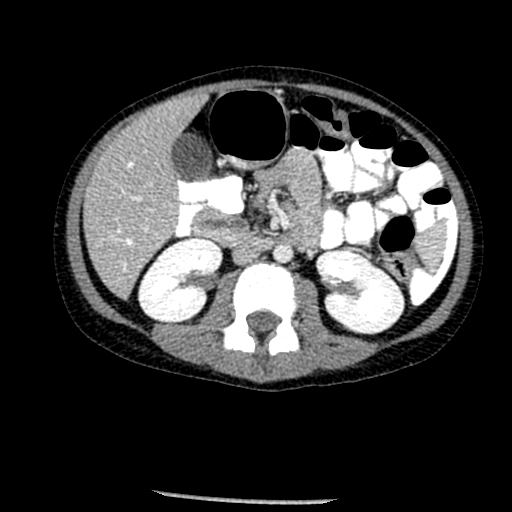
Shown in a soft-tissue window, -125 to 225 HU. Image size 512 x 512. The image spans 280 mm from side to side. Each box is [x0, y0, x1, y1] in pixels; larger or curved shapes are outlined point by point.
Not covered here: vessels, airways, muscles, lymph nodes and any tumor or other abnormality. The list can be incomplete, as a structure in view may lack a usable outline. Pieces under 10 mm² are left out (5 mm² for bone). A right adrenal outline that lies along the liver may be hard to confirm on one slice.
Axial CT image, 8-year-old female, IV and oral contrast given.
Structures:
[{"structure": "liver", "location": ["outline 201,93 207,94 206,99 170,148 179,197 175,226 143,264 124,299 102,281 88,248 84,228 86,184 103,150 130,121 160,104"]},
{"structure": "gallbladder", "location": ["[171, 132, 211, 180]"]},
{"structure": "spleen", "location": ["[412, 217, 446, 274]"]},
{"structure": "stomach", "location": ["outline 242,89 257,89 273,94 280,101 286,116 286,139 280,154 266,165 249,169 233,165 218,152 212,142 208,125 210,112 218,98"]},
{"structure": "duodenum", "location": ["[192, 209, 249, 245]"]},
{"structure": "small intestine", "location": ["outline 307,92 355,102 391,118 421,141 445,177 455,205 457,243 439,284 420,306 412,304 408,287 420,270 433,276 440,268 448,238 448,223 444,216 419,230 409,215 398,213 380,228 366,250 349,246 325,248 310,258 303,255 292,241 292,203 288,195 278,188 259,185 257,173 275,164 287,149 290,112 297,99"]},
{"structure": "large intestine", "location": ["outline 218,169 235,172 240,176 240,193 243,209 233,211 213,205 202,207 192,215 189,231 184,235 178,235 177,226 181,207 179,178 189,182 197,182 208,178", "[192, 113, 206, 131]", "[377, 216, 417, 285]"]},
{"structure": "right kidney", "location": ["outline 192,237 208,239 221,249 221,261 205,294 205,302 195,314 183,321 165,322 154,319 143,311 139,303 142,280 165,249"]},
{"structure": "left kidney", "location": ["outline 331,250 348,250 364,256 397,284 403,296 404,307 390,326 376,333 363,333 343,325 327,312 325,298 331,290 322,282 316,259 320,253"]},
{"structure": "bones", "location": ["outline 258,264 280,267 288,272 292,279 294,289 292,299 295,307 290,316 290,325 297,338 295,350 279,351 274,354 270,352 269,343 276,335 276,329 282,318 266,308 256,309 245,317 247,333 254,342 252,351 228,349 224,344 224,330 235,321 236,310 233,304 236,284 246,269"]},
{"structure": "skin surface", "location": ["outline 251,65 316,70 365,86 423,123 449,149 463,170 481,218 481,276 473,304 458,330 440,350 424,361 351,383 258,391 133,363 90,340 70,317 56,278 53,230 60,189 80,149 110,117 149,94 209,72"]}]